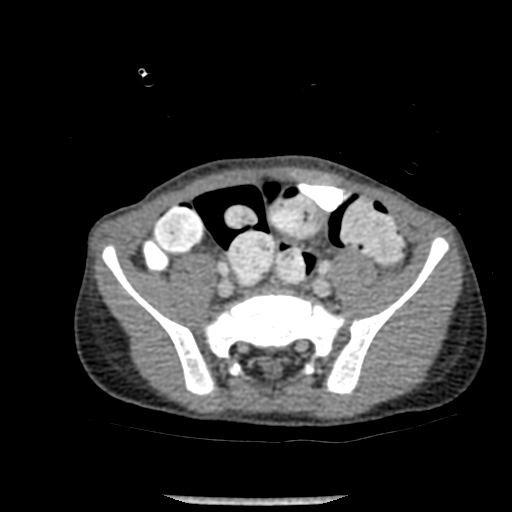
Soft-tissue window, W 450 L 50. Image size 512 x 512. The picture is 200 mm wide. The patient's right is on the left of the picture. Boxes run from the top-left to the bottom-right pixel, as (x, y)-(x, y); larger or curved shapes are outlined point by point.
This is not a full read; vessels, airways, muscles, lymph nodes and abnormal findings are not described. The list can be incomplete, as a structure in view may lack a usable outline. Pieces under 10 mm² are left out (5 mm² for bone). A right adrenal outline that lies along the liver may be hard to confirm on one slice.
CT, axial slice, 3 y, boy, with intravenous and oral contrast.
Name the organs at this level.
Large intestine and small intestine.
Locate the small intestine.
Outline (299, 182) (308, 184) (333, 185) (349, 190) (350, 193) (333, 209) (327, 210) (320, 206) (306, 194) (299, 187); about 1.3 cm² on this slice.
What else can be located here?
- Large intestine: outline (262, 180) (293, 183) (328, 212) (353, 192) (379, 198) (389, 208) (405, 238) (406, 258) (397, 269) (385, 271) (363, 253) (344, 248) (323, 253) (312, 276) (302, 285) (284, 285) (270, 272) (256, 285) (241, 287) (236, 283) (224, 255) (204, 233) (195, 248) (187, 253) (175, 254) (161, 247) (169, 258) (162, 271) (151, 271) (146, 267) (142, 246) (148, 240) (156, 242) (153, 222) (166, 206) (217, 186); about 27.4 cm² on this slice
- Skeleton: outline (108, 246) (114, 249) (119, 267) (132, 288) (164, 317) (190, 331) (213, 383) (211, 391) (199, 394) (187, 388) (182, 363) (169, 334) (128, 293) (104, 261) (102, 254); outline (270, 294) (289, 295) (308, 301) (312, 307) (319, 305) (331, 315) (343, 319) (326, 355) (316, 355) (315, 344) (309, 338) (294, 339) (278, 346) (237, 340) (229, 346) (227, 357) (221, 357) (212, 350) (206, 332) (209, 325) (236, 304) (254, 296); (230, 365)-(238, 373); outline (438, 237) (447, 243) (448, 248) (422, 284) (375, 333) (363, 357) (354, 387) (349, 393) (330, 391) (327, 385) (328, 378) (335, 362) (351, 339) (350, 328) (353, 322) (376, 315) (396, 302) (417, 279) (428, 258) (432, 243)
- Outer skin contour: outline (278, 155) (322, 158) (356, 170) (436, 212) (456, 229) (481, 291) (486, 317) (486, 345) (477, 374) (455, 399) (428, 411) (358, 425) (336, 428) (259, 427) (202, 422) (139, 407) (108, 394) (88, 375) (76, 348) (74, 312) (87, 243) (94, 226) (107, 214) (201, 164) (230, 158)